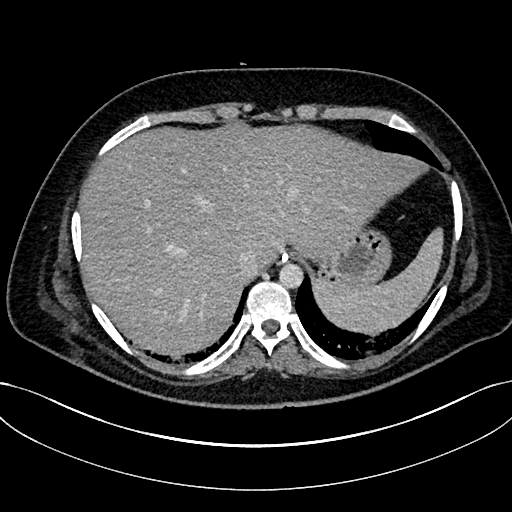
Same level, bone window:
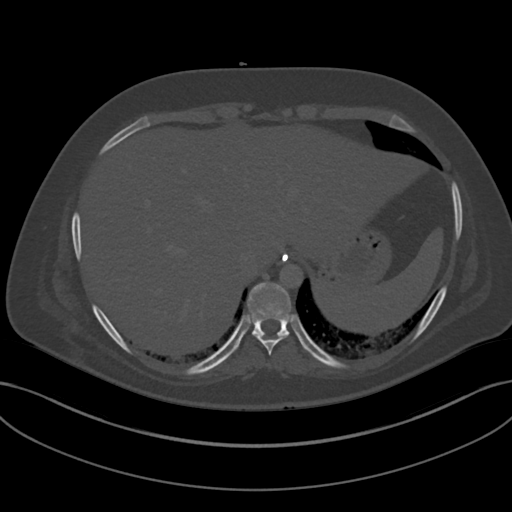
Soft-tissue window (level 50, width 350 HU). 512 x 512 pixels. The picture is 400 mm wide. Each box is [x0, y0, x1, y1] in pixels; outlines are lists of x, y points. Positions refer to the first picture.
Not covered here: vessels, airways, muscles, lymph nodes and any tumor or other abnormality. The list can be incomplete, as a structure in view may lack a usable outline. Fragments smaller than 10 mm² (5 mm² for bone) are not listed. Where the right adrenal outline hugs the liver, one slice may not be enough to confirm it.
CT, axial slice, 15-year-old boy, contrast given.
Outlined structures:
The liver is at outline 289,124 311,126 369,148 409,156 428,168 367,223 316,260 307,258 291,246 281,249 267,267 244,285 228,327 204,349 169,355 144,348 126,337 94,296 83,260 82,208 90,179 102,159 130,136 151,128 206,130 228,125 266,127; 301.9 cm². Spinal canal: [263, 319, 278, 333]. Esophagus at [276, 249, 292, 266]; 1.3 cm². Left lung at outline 306,280 309,283 313,302 321,315 336,328 335,332 337,333 338,331 343,331 358,334 364,337 361,342 348,342 340,338 333,346 330,346 329,341 326,343 322,341 316,342 310,336 304,327 296,309 296,298 298,291; outline 368,121 376,122 388,128 404,132 416,138 435,157 439,164 438,166 433,165 409,153 400,153 397,151 379,149 374,144 372,135 366,125; outline 420,310 423,310 422,315 412,329 407,332 405,330 404,323; 19.0 cm². Spleen at outline 437,228 442,230 442,249 437,271 420,302 401,323 375,332 353,331 339,327 322,311 314,294 315,281 350,290 382,284 403,272 413,262 427,238; 34.4 cm². Stomach at outline 366,228 382,234 389,244 391,259 381,277 374,284 360,288 341,287 319,277 317,267 320,259; 19.2 cm². The bones are at [71, 213, 81, 259]; outline 92,305 95,305 104,313 122,338 130,352 126,351 121,347 105,330 93,312; outline 145,116 147,117 149,125 138,129 104,152 100,153 104,145 115,134; outline 262,282 277,284 286,291 290,305 288,313 296,315 310,339 344,367 329,366 316,359 302,346 292,327 293,323 289,321 286,324 288,335 273,346 270,354 252,334 254,325 250,323 238,346 221,363 201,373 186,372 216,352 228,340 242,317 250,313 248,298 251,290 with a hole 269,317 280,322 280,330 275,339 262,337 264,332 260,325 264,319; outline 393,115 402,119 412,128 413,131 399,129 397,127 389,125; outline 444,286 446,291 440,306 425,329 413,340 420,322 438,292; [452, 182, 462, 239]. Skin surface: outline 240,67 342,68 370,72 414,88 444,110 479,155 510,213 510,327 378,391 345,401 291,409 216,409 157,399 76,367 20,335 10,321 6,304 12,258 30,207 52,165 74,133 109,100 152,78 190,70.